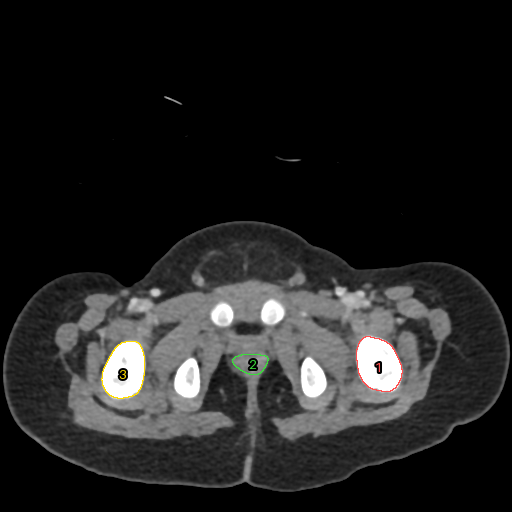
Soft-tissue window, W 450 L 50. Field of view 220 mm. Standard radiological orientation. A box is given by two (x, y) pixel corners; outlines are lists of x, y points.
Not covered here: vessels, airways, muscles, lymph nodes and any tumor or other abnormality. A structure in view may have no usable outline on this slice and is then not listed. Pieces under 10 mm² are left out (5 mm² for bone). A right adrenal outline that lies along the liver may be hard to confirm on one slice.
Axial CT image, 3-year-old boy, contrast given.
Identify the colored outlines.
1: upper left femur
2: rectum
3: upper right femur
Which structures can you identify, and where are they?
Upper right femur at outline (125, 341) (136, 341) (140, 344) (144, 355) (144, 375) (141, 387) (136, 394) (117, 398) (109, 395) (105, 391) (101, 378) (103, 368) (112, 351) (118, 344). Rectum: outline (241, 354) (265, 355) (267, 356) (268, 360) (265, 367) (260, 373) (249, 374) (240, 370) (232, 362) (232, 359) (235, 356). The prostate gland is at (242, 335)-(258, 347). Upper left femur at outline (365, 336) (379, 338) (389, 343) (399, 359) (402, 369) (401, 378) (396, 387) (390, 391) (381, 391) (368, 387) (362, 381) (358, 373) (356, 349) (359, 341). Remaining bones at outline (189, 358) (194, 359) (197, 364) (199, 372) (199, 390) (193, 397) (184, 397) (175, 390) (174, 380) (180, 366); (211, 303)-(233, 324); (261, 300)-(283, 323); outline (307, 357) (311, 358) (320, 367) (326, 381) (326, 386) (324, 390) (315, 397) (307, 396) (304, 393) (301, 385) (301, 367) (304, 360). The body surface (skin) is at outline (232, 221) (258, 221) (280, 226) (362, 267) (442, 262) (465, 270) (487, 289) (510, 325) (510, 379) (483, 414) (438, 443) (414, 454) (368, 467) (334, 483) (299, 492) (124, 481) (82, 469) (57, 457) (32, 439) (18, 425) (1, 397) (1, 347) (30, 298) (52, 280) (72, 273) (97, 272) (121, 280) (135, 279) (186, 236).